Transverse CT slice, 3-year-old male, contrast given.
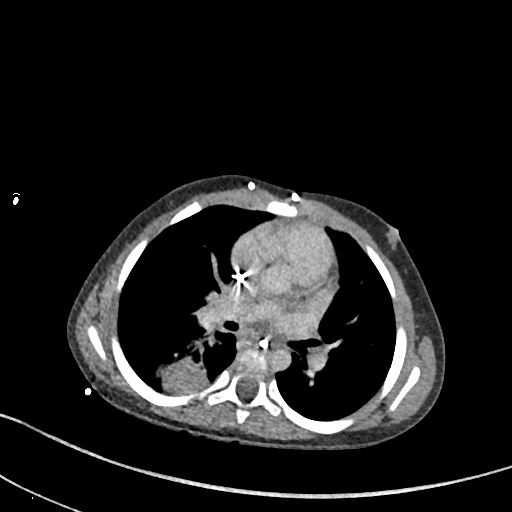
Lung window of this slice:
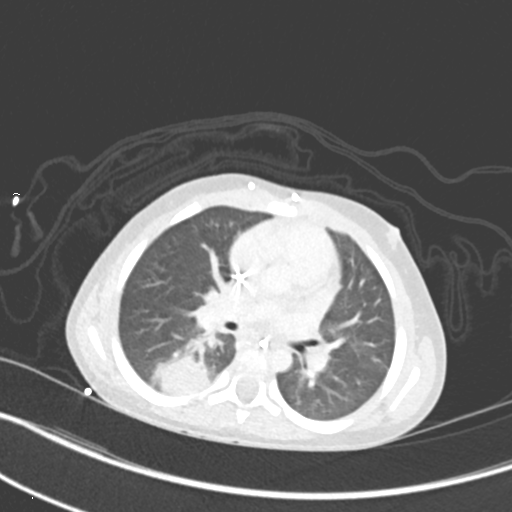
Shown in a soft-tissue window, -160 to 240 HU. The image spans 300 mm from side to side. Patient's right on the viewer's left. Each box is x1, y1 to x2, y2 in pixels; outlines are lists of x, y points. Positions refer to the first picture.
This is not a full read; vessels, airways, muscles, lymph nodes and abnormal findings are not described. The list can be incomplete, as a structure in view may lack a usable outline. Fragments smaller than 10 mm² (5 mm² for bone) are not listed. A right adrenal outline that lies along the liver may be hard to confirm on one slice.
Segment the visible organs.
| Structure | Location |
|---|---|
| Right lung | outline [211, 206, 266, 212, 270, 217, 237, 234, 229, 248, 231, 278, 228, 281, 220, 275, 218, 259, 209, 250, 211, 275, 217, 289, 212, 287, 205, 293, 202, 296, 204, 303, 188, 314, 195, 318, 199, 332, 182, 350, 178, 349, 169, 359, 160, 362, 153, 371, 151, 383, 147, 383, 130, 364, 118, 334, 118, 313, 124, 285, 155, 238, 167, 228]; outline [218, 334, 231, 334, 233, 336, 235, 339, 235, 342, 233, 344, 235, 348, 235, 354, 228, 365, 218, 373, 213, 374, 204, 362, 204, 353, 208, 349, 215, 348, 223, 343, 218, 338] |
| Heart | outline [279, 218, 305, 220, 320, 226, 331, 242, 337, 263, 338, 281, 333, 296, 313, 331, 301, 339, 287, 338, 245, 323, 228, 311, 226, 303, 227, 290, 235, 278, 231, 262, 235, 242, 252, 228] |
| Spinal canal | outline [245, 376, 251, 376, 255, 378, 259, 385, 257, 394, 252, 399, 249, 400, 240, 398, 236, 393, 237, 382, 240, 378] |
| Esophagus | outline [255, 331, 267, 332, 273, 336, 275, 340, 275, 346, 267, 353, 247, 344, 248, 336] |
| Left lung | outline [331, 232, 347, 235, 379, 273, 391, 301, 395, 342, 391, 362, 381, 384, 364, 403, 336, 419, 313, 419, 286, 402, 278, 388, 276, 375, 286, 371, 296, 356, 303, 365, 299, 370, 301, 379, 306, 379, 307, 386, 311, 388, 326, 367, 331, 351, 345, 340, 338, 337, 327, 341, 321, 326, 324, 315, 342, 287, 340, 260] with a hole [357, 313, 360, 315, 354, 324, 339, 326] |
| Skeleton | x1=88 y1=327 x2=103 y2=356; outline [113, 342, 117, 343, 129, 366, 149, 388, 164, 396, 187, 396, 188, 399, 184, 403, 179, 405, 157, 405, 140, 395, 128, 383, 120, 371, 114, 356]; outline [142, 242, 145, 244, 143, 249, 122, 284, 119, 286, 119, 276, 126, 259, 130, 253]; x1=172 y1=203 x2=199 y2=222; outline [224, 372, 228, 375, 227, 383, 219, 388, 216, 388, 203, 394, 210, 386, 212, 386, 218, 380]; outline [233, 379, 236, 379, 235, 393, 238, 402, 228, 399, 216, 403, 210, 403, 208, 401, 210, 395, 224, 391, 231, 384]; x1=237 y1=411 x2=247 y2=421; outline [261, 384, 264, 384, 265, 394, 269, 401, 279, 409, 278, 413, 275, 415, 272, 414, 262, 404, 252, 404, 253, 400, 259, 391]; outline [271, 202, 282, 202, 287, 204, 295, 209, 295, 213, 293, 215, 282, 215, 270, 211, 268, 209, 268, 205]; outline [272, 382, 275, 383, 276, 388, 284, 402, 301, 416, 309, 420, 318, 422, 348, 420, 350, 423, 342, 429, 332, 433, 321, 433, 302, 427, 291, 420, 286, 415, 284, 409, 280, 404, 270, 396, 268, 392, 269, 386]; outline [369, 249, 371, 249, 379, 257, 389, 273, 393, 283, 394, 292, 392, 294, 382, 275, 370, 257, 368, 253]; outline [399, 330, 402, 330, 405, 334, 405, 355, 396, 380, 391, 388, 384, 394, 382, 392, 384, 383, 394, 357, 396, 339]; outline [415, 368, 417, 368, 419, 371, 419, 376, 417, 380, 405, 393, 396, 406, 392, 408, 392, 404] |
| Outer skin contour | outline [221, 175, 248, 176, 285, 188, 343, 198, 367, 208, 398, 233, 435, 310, 445, 351, 439, 394, 416, 424, 388, 441, 368, 447, 260, 447, 208, 439, 155, 425, 113, 407, 90, 388, 72, 354, 67, 336, 70, 311, 88, 274, 124, 227, 149, 205, 179, 186] |